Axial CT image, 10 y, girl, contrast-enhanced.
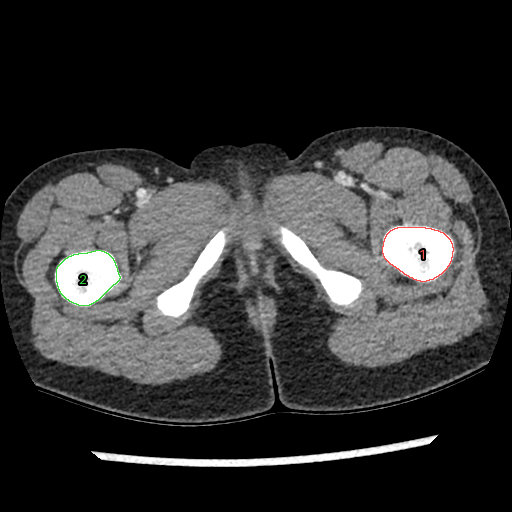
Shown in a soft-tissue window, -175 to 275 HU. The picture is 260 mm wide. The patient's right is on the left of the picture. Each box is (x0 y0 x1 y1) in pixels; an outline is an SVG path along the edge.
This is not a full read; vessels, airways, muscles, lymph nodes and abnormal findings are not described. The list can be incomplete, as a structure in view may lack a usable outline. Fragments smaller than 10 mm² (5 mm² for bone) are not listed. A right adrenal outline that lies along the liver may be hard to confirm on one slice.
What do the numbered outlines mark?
1: left proximal femur
2: right proximal femur
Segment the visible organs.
Right proximal femur: outline M95 250L104 251L113 258L120 278L95 302L89 305H78L69 301L60 293L56 282V268L68 256Z; about 6.9 cm² on this slice
Left proximal femur: outline M397 227H425L443 232L450 239L453 247L451 261L447 268L433 279L420 281L409 277L390 264L383 256L382 246L386 234Z; about 7.9 cm² on this slice
Other bones: outline M220 231L223 232L225 239L221 253L213 265L198 280L187 309L176 317L162 313L157 306L158 296L167 289L181 282L189 274L207 244Z; outline M282 228L289 230L301 239L324 269L341 272L357 279L361 284V290L358 296L347 305L338 304L332 301L316 274L296 260L282 243Z
Outer skin contour: outline M365 126L415 128L449 140L484 170L510 213V300L491 353L476 373L429 395L379 409L344 414H306L274 408L251 419L198 426L149 423L107 414L51 395L37 385L19 351L1 300L0 272L1 212L14 189L32 171L60 156L109 148L144 149L179 162L216 146L270 144L296 152L328 133Z